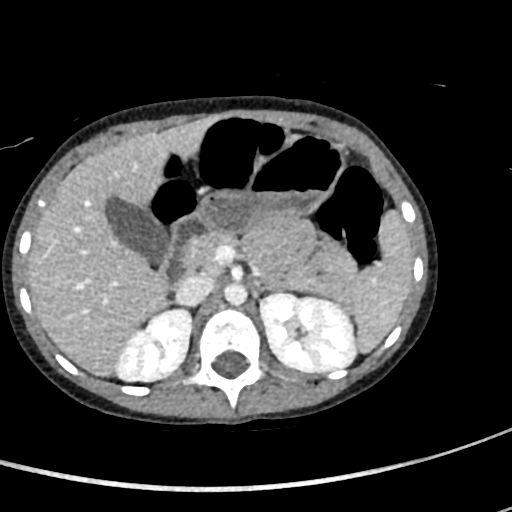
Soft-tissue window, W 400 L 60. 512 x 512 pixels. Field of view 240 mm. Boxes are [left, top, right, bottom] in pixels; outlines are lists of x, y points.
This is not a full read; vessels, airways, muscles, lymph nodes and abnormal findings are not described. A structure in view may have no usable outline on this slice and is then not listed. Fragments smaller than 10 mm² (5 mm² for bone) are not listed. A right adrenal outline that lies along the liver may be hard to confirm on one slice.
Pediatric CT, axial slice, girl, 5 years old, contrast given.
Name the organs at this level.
Spinal canal, liver, gallbladder, spleen, stomach, pancreas, duodenum, small intestine, large intestine, right kidney and left kidney.
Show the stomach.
Outline 301,137 327,140 341,155 339,174 322,203 310,212 296,207 272,209 241,233 211,228 207,224 199,208 206,196 245,189 264,162; 15.6 cm².
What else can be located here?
- Spinal canal: outline 227,352 236,352 240,354 245,361 245,367 243,370 237,376 231,379 221,375 215,367 217,358 221,354
- Liver: outline 211,116 219,117 203,130 201,143 195,151 185,156 174,149 167,153 157,186 147,203 140,204 114,193 103,201 102,210 109,233 154,273 167,305 121,344 111,375 90,373 56,344 42,325 32,302 28,264 44,211 63,180 100,152 135,136; 48.5 cm²
- Gallbladder: outline 111,196 122,198 138,205 166,229 169,236 169,245 163,259 159,263 150,263 119,241 113,234 105,213 106,201; 5.8 cm²
- Spleen: outline 389,209 395,209 399,213 409,239 412,252 410,280 402,309 388,334 373,349 361,353 357,344 358,325 355,318 358,275 368,266 384,265 378,233 382,218; 11.2 cm²
- Pancreas: outline 211,231 222,231 234,235 239,242 238,245 234,247 229,243 219,243 216,246 215,260 225,268 220,275 209,276 204,274 190,274 190,244 193,240 203,237; outline 325,240 331,240 342,246 355,261 356,303 353,314 326,296 295,290 268,290 265,286 265,277 269,274 296,272 305,267 with a hole 318,267 325,269 328,274 324,282 319,282 315,278 315,270; 10.3 cm²
- Duodenum: outline 190,214 198,215 206,225 207,230 203,234 194,237 189,241 187,245 187,274 177,289 169,293 162,285 160,269 170,248 172,239 171,227 174,223; 4.1 cm²
- Small intestine: outline 280,209 305,214 313,224 318,246 309,261 299,269 262,273 259,267 245,255 242,240 257,221 268,213; [314, 267, 327, 283]; 8.6 cm²
- Large intestine: outline 172,151 183,161 185,176 196,190 196,204 193,211 165,224 158,221 152,215 149,210 149,205 160,185 165,162; outline 228,117 272,123 280,126 286,134 282,147 256,167 247,185 242,188 217,188 208,185 201,178 197,164 205,132 221,119; outline 352,165 362,166 373,175 382,189 385,202 376,234 376,255 370,263 361,268 358,267 353,254 342,243 325,234 315,221 316,211 331,196 344,169; 24.6 cm²
- Right kidney: outline 173,309 186,310 191,318 187,352 181,364 172,373 157,381 122,379 116,372 116,361 123,346 132,335 143,329 154,317; 8.6 cm²
- Left kidney: outline 275,293 287,293 297,298 322,298 342,308 353,329 356,344 353,361 343,369 324,373 304,372 282,363 270,348 259,312 260,301; 13.5 cm²
- Bones: [19, 232, 30, 253]; [20, 288, 30, 312]; [56, 355, 77, 374]; [122, 386, 149, 395]; outline 229,309 240,312 251,321 259,339 258,368 261,372 252,384 241,388 233,406 226,393 219,387 188,382 201,369 200,340 206,324 215,314 with a hole 229,348 240,351 251,363 243,373 234,379 226,379 218,375 210,366 219,353; [329, 370, 346, 379]; [384, 327, 400, 347]; [402, 202, 415, 222]; [413, 258, 423, 280]
- Skin surface: outline 244,95 300,98 337,108 366,125 397,159 422,196 435,235 437,284 425,327 401,360 372,386 338,405 302,417 237,425 167,425 109,415 80,403 52,383 30,360 1,304 1,239 22,197 60,145 97,119 154,102